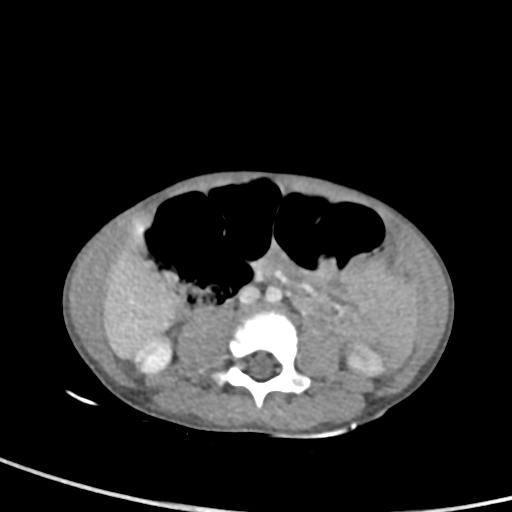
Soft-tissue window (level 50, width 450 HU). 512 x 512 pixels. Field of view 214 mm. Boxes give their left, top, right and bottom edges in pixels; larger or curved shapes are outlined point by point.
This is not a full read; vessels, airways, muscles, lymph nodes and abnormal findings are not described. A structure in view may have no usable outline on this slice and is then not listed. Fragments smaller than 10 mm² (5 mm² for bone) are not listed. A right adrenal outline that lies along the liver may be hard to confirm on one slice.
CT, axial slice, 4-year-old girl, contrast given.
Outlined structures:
| Label | Position |
|---|---|
| Liver | outline (131, 234) (135, 236) (149, 268) (169, 293) (173, 305) (173, 320) (165, 330) (144, 339) (131, 357) (124, 359) (114, 352) (108, 341) (104, 307) (116, 262) |
| Small bowel | outline (395, 249) (403, 255) (418, 294) (417, 330) (409, 356) (395, 351) (381, 353) (363, 339) (353, 339) (342, 348) (328, 324) (292, 305) (289, 293) (299, 275) (320, 280) (333, 278) |
| Large bowel | outline (260, 174) (271, 176) (295, 190) (373, 206) (385, 218) (394, 246) (381, 255) (325, 278) (302, 273) (273, 251) (257, 264) (253, 281) (231, 301) (210, 311) (184, 311) (169, 286) (148, 262) (136, 235) (138, 224) (170, 194); left=384, top=353, right=404, bottom=378 |
| Right kidney | left=132, top=337, right=172, bottom=374 |
| Left kidney | left=345, top=341, right=384, bottom=376 |
| Bone | outline (267, 312) (284, 316) (293, 326) (297, 339) (293, 368) (298, 375) (306, 377) (309, 384) (300, 392) (270, 391) (258, 406) (246, 387) (233, 385) (227, 380) (220, 381) (218, 376) (233, 367) (237, 367) (256, 382) (266, 382) (281, 373) (282, 365) (270, 351) (257, 349) (237, 357) (230, 348) (236, 332) (247, 320) |
| Body surface (skin) | outline (242, 171) (307, 175) (341, 184) (405, 217) (423, 233) (441, 258) (454, 300) (447, 343) (427, 378) (382, 415) (317, 433) (254, 435) (191, 429) (169, 419) (148, 416) (122, 401) (101, 383) (76, 350) (64, 320) (63, 289) (69, 268) (89, 237) (120, 210) (178, 182) (202, 174) |